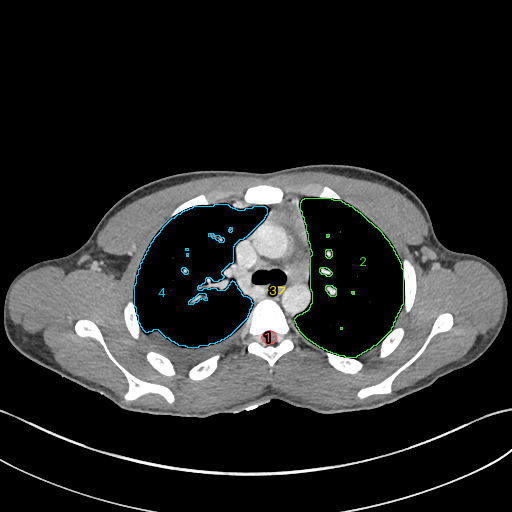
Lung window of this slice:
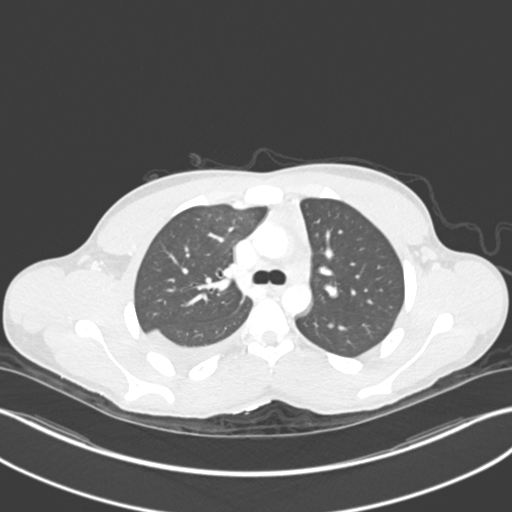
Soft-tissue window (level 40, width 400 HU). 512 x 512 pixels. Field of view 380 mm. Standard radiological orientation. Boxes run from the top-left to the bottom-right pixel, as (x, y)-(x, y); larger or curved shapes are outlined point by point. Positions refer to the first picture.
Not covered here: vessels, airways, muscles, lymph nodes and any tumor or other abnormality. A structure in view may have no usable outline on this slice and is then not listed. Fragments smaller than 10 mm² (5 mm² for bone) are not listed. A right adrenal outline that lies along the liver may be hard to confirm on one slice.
Pediatric CT, axial slice, 15 y, male, with contrast.
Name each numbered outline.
1: spinal canal
2: left lung
3: esophagus
4: right lung
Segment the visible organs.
- Spinal canal: (261, 330)-(276, 344)
- Right lung: outline (214, 204) (228, 204) (238, 210) (253, 206) (267, 208) (264, 219) (234, 245) (233, 262) (221, 272) (224, 277) (218, 281) (207, 277) (197, 287) (199, 290) (224, 290) (232, 280) (253, 303) (247, 318) (224, 339) (187, 347) (171, 341) (157, 329) (148, 332) (142, 329) (134, 306) (134, 285) (140, 263) (162, 227) (193, 206) with a hole (209, 233) (218, 235) (224, 240) (220, 242) (209, 236) with a hole (199, 293) (204, 293) (207, 299) (201, 298) (189, 304); 69.6 cm²
- Left lung: outline (304, 198) (331, 198) (352, 206) (382, 232) (403, 269) (403, 304) (391, 330) (376, 345) (356, 357) (345, 357) (319, 347) (299, 331) (294, 321) (312, 302) (312, 252) (300, 210) (300, 202) with a hole (327, 249) (332, 252) (329, 258) (325, 255) with a hole (321, 267) (332, 273) (329, 276) (322, 274) (319, 271) with a hole (327, 285) (336, 289) (334, 296) (325, 289); 68.5 cm²
- Thymus: outline (280, 203) (292, 204) (297, 207) (303, 223) (307, 245) (295, 230) (288, 224) (279, 219) (268, 217) (274, 206); 3.9 cm²
- Esophagus: (267, 285)-(284, 294)
- Bones: outline (79, 320) (89, 320) (96, 325) (100, 331) (108, 351) (125, 370) (142, 381) (166, 387) (172, 393) (174, 398) (173, 401) (170, 403) (161, 394) (154, 392) (144, 393) (135, 399) (126, 399) (125, 395) (129, 390) (129, 383) (125, 374) (110, 358) (103, 345) (97, 339) (91, 336) (80, 336) (77, 334) (75, 330) (75, 325); outline (129, 303) (133, 305) (135, 317) (137, 320) (138, 335) (136, 338) (130, 333) (125, 323) (124, 310); outline (150, 352) (158, 353) (167, 358) (172, 365) (174, 373) (170, 376) (167, 376) (159, 372) (149, 362) (147, 358) (147, 355); outline (201, 195) (204, 196) (207, 203) (191, 205) (173, 214) (174, 211) (182, 204); outline (214, 356) (218, 357) (216, 361) (216, 367) (208, 376) (200, 380) (195, 380) (190, 377) (189, 373) (195, 366); outline (259, 185) (267, 185) (278, 188) (282, 193) (281, 200) (275, 203) (252, 203) (246, 201) (245, 196) (248, 189); (247, 405)-(256, 408); outline (285, 339) (289, 340) (293, 344) (293, 347) (289, 351) (282, 354) (274, 362) (273, 365) (270, 365) (268, 361) (261, 356) (248, 351) (248, 346) (253, 342) (258, 343) (264, 348) (269, 346) (275, 348); outline (265, 299) (269, 299) (275, 302) (280, 308) (288, 327) (285, 333) (279, 334) (271, 329) (267, 329) (259, 335) (254, 335) (250, 332) (251, 315) (255, 307) (262, 300); (320, 187)-(338, 197); outline (328, 354) (356, 360) (361, 364) (361, 367) (355, 373) (346, 373) (340, 371) (330, 363); outline (443, 313) (448, 313) (451, 315) (453, 319) (452, 326) (448, 330) (438, 332) (430, 338) (423, 351) (392, 380) (391, 390) (388, 393) (373, 393) (365, 397) (360, 397) (358, 395) (358, 393) (362, 389) (381, 383) (408, 362) (421, 349) (426, 342) (435, 321); outline (398, 328) (400, 328) (403, 331) (402, 338) (396, 347) (389, 354) (382, 357) (382, 343) (395, 329); outline (405, 261) (407, 261) (413, 268) (416, 280) (415, 297) (413, 304) (409, 310) (406, 309) (406, 290) (404, 277)
- Skin surface: outline (319, 164) (364, 168) (399, 182) (421, 202) (435, 235) (444, 246) (454, 252) (481, 258) (497, 271) (507, 292) (507, 311) (497, 335) (478, 357) (418, 391) (373, 409) (324, 413) (274, 400) (244, 411) (186, 417) (125, 409) (100, 393) (33, 361) (10, 341) (1, 314) (13, 281) (35, 264) (61, 258) (77, 250) (106, 213) (134, 190) (161, 178) (187, 172) (221, 170) (262, 174)